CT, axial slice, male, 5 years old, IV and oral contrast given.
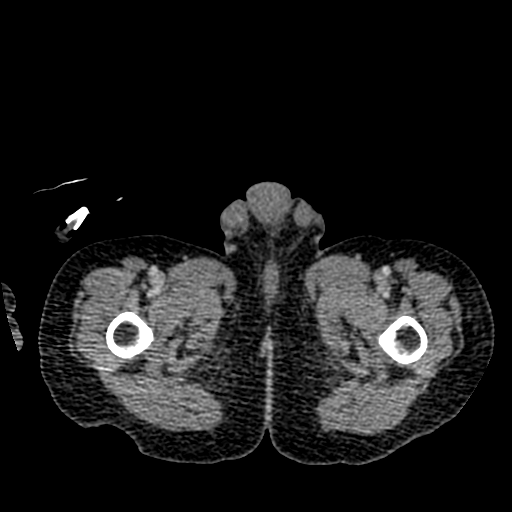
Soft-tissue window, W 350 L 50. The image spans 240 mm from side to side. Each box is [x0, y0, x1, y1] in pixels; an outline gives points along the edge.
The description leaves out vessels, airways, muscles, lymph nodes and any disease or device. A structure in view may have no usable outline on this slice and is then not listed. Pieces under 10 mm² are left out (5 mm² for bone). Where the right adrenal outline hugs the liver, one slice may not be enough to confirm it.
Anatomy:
Right proximal femur at outline 124,312 132,312 135,314 149,328 152,335 149,343 142,350 131,357 122,357 115,354 110,350 106,341 106,332 109,325 117,316. Left proximal femur: outline 402,316 409,316 414,319 421,326 426,336 426,346 423,352 416,359 407,363 402,363 391,357 381,346 379,341 380,336 385,330. Skin surface at outline 266,182 285,187 311,205 319,214 327,235 334,240 356,236 421,240 448,250 472,270 491,309 493,345 482,373 457,412 437,429 385,457 368,463 339,465 301,463 269,446 215,463 166,461 144,453 115,429 81,425 66,416 45,384 37,334 50,285 68,257 87,244 146,234 168,236 203,246 214,245 221,234 218,223 221,210 252,187.